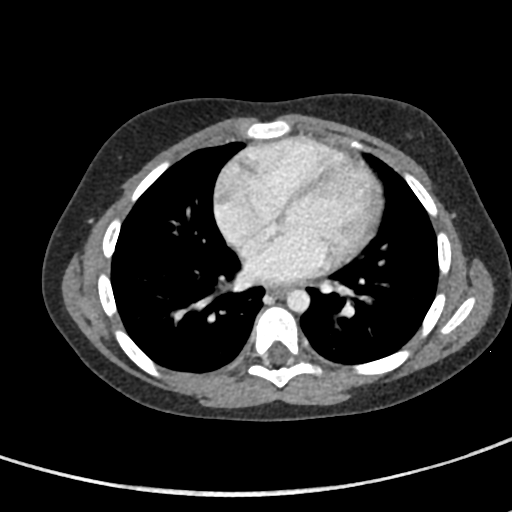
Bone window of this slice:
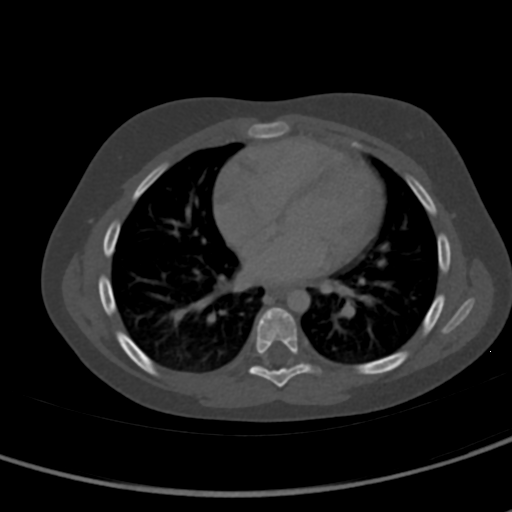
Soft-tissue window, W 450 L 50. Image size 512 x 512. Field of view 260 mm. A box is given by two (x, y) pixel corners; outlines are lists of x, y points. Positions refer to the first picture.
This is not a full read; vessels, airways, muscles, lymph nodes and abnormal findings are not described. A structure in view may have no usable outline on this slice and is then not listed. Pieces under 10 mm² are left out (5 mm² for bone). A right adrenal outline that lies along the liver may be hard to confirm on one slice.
Axial CT, 5-year-old female, with contrast.
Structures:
| Label | Position |
|---|---|
| Vertebral canal | (267, 342)-(290, 365) |
| Right lung | outline (234, 142) (241, 147) (217, 173) (211, 193) (211, 212) (221, 237) (239, 265) (229, 278) (220, 273) (212, 291) (171, 310) (167, 316) (176, 327) (188, 313) (201, 312) (224, 294) (238, 295) (259, 287) (263, 289) (261, 305) (247, 338) (229, 361) (207, 370) (175, 369) (149, 356) (124, 325) (112, 287) (112, 258) (124, 221) (138, 199) (168, 169) (197, 150) with a hole (219, 309) (225, 309) (227, 313) (218, 315) (213, 324) (207, 324) (205, 317) |
| Left lung | outline (374, 159) (390, 168) (409, 187) (427, 215) (437, 250) (435, 292) (417, 328) (394, 351) (368, 361) (337, 361) (314, 347) (300, 321) (312, 305) (313, 294) (336, 295) (337, 302) (342, 304) (329, 314) (331, 329) (327, 337) (335, 330) (345, 335) (348, 331) (340, 324) (341, 318) (351, 320) (360, 304) (373, 308) (382, 302) (371, 293) (361, 292) (360, 287) (368, 284) (393, 289) (392, 281) (368, 281) (362, 274) (357, 277) (356, 286) (350, 286) (338, 277) (367, 256) (372, 257) (371, 252) (384, 221) (388, 202) (386, 184) (372, 163) with a hole (384, 241) (390, 243) (390, 251) (383, 255) (375, 248) with a hole (382, 255) (388, 263) (378, 268) (374, 261) with a hole (368, 318) (375, 338) (371, 347) (365, 330) |
| Heart | outline (296, 134) (320, 140) (361, 161) (380, 186) (381, 212) (371, 238) (344, 264) (315, 279) (273, 284) (246, 271) (243, 261) (218, 225) (213, 208) (214, 191) (220, 171) (239, 151) |
| Esophagus | (267, 286)-(286, 298) |
| Bone | (98, 277)-(115, 313); (103, 222)-(119, 255); outline (119, 333) (123, 333) (126, 335) (151, 361) (155, 370) (153, 373) (150, 373) (140, 367) (125, 352) (117, 338) (117, 335); outline (161, 165) (165, 167) (160, 174) (140, 194) (135, 196) (134, 192) (138, 185) (148, 174); (249, 122)-(287, 137); outline (300, 363) (308, 364) (314, 367) (316, 371) (312, 373) (301, 373) (295, 375) (282, 385) (277, 385) (268, 379) (251, 372) (251, 369) (254, 366) (260, 366) (269, 370) (277, 370) (281, 368) (288, 368); (256, 308)-(297, 352); outline (398, 352) (405, 353) (406, 356) (404, 360) (396, 367) (388, 371) (382, 373) (362, 373) (358, 369) (359, 366) (362, 364) (379, 360); outline (410, 177) (414, 178) (425, 189) (435, 205) (434, 212) (430, 212) (418, 198) (408, 182) (408, 178); outline (439, 296) (443, 298) (442, 310) (434, 325) (428, 331) (425, 331) (425, 317) (435, 299); (438, 235)-(450, 270); (444, 300)-(472, 331) |
| Body surface (skin) | outline (340, 93) (380, 96) (410, 104) (426, 113) (458, 152) (483, 205) (510, 251) (510, 319) (489, 346) (447, 380) (401, 403) (363, 413) (287, 421) (211, 419) (163, 412) (127, 397) (90, 370) (48, 313) (42, 293) (42, 267) (48, 242) (62, 212) (91, 161) (109, 137) (134, 116) (178, 100) (229, 98) (278, 101) |